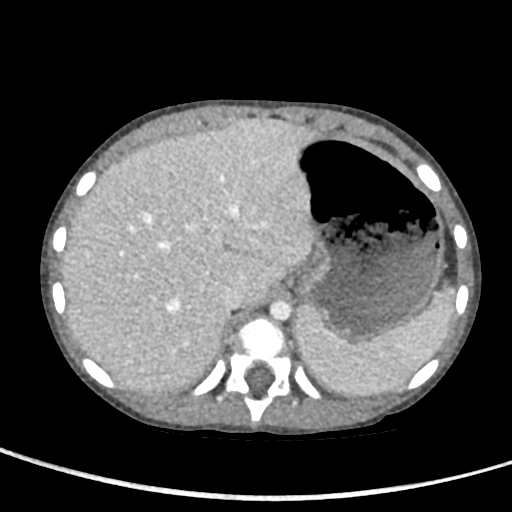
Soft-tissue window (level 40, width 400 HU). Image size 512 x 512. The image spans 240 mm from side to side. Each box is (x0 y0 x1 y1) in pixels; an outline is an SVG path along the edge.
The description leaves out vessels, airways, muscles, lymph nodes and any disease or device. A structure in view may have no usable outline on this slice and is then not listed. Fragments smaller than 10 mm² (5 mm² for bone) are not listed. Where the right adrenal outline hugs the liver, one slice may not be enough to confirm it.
CT, axial slice, 4-year-old male, contrast given.
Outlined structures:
Spinal canal: outline M255 365L266 366L271 373V381L264 388H255L248 383L247 372L252 366Z
Liver: outline M256 118L282 120L320 134L301 144L295 154L296 166L305 187L311 249L258 299L244 302L227 312L217 349L198 377L166 390L132 387L95 362L71 329L62 268L74 214L97 180L126 156L165 140L211 132L241 120Z
Spleen: outline M445 279L454 289L448 329L436 350L402 383L377 394L353 395L328 388L309 370L296 338V317L300 306L313 310L336 337L351 344H360L416 317L430 304Z
Stomach: outline M324 137L356 142L398 167L433 201L442 226L439 273L423 306L402 323L362 339H348L334 333L302 296L304 283L322 263V252L311 231L307 188L297 154L305 143Z
Bones: (52 283 65 312); (53 227 66 251); (76 172 95 195); (83 359 113 387); (194 360 224 395); outline M258 319H264L271 323L281 333L282 345L274 357L288 358L290 366L287 375V393L275 395L265 407L259 419L253 420L245 399L261 401L268 397V390L276 378L273 368L263 359H253L243 374V379L248 387L245 393L236 390L229 391L227 382L232 372V356L234 354H249L244 346L240 331L250 322Z; (295 367 319 398); (408 360 437 388); (417 165 440 191); (454 225 466 247); (455 286 468 313)
Skin surface: outline M210 99L321 102L364 110L405 131L442 168L463 203L475 233L481 286L475 317L461 349L439 381L419 400L375 424L348 431L310 435L215 431L171 433L147 427L113 407L90 389L67 362L50 329L40 288L42 242L58 199L85 160L128 122L159 108Z